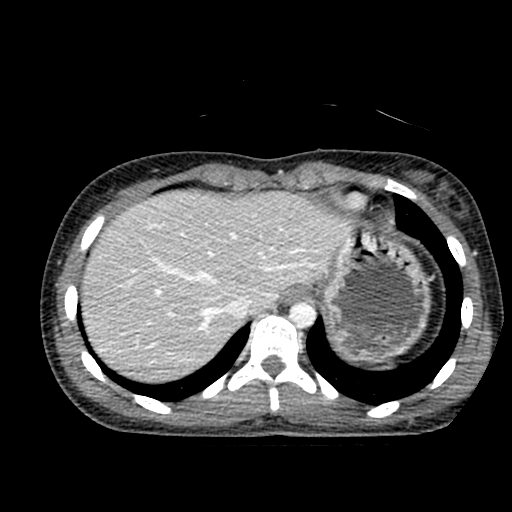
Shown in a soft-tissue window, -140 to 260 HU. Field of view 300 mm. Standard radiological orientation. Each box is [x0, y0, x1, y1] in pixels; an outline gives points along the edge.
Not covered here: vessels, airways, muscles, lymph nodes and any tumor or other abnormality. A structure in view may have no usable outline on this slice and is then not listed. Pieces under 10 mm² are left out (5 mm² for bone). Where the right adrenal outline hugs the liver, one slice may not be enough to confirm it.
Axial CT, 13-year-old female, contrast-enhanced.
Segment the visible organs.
Spinal canal: outline 271,355 279,356 286,364 285,367 275,375 269,374 261,365 262,360 265,357. Right lung at outline 243,328 248,329 247,338 228,368 201,389 178,399 158,399 143,393 137,393 113,379 108,373 108,371 111,371 124,380 144,386 154,387 172,384 195,374 208,365 223,350 234,335. Left lung at outline 396,196 414,204 429,219 457,265 461,278 459,330 443,364 420,388 386,401 362,401 335,387 312,362 307,342 317,321 321,322 329,351 342,364 360,372 384,373 398,370 423,356 439,338 448,310 444,272 434,253 421,239 398,225. Heart at outline 355,190 362,192 367,197 367,209 361,214 353,214 343,211 336,205 334,200 334,194 337,191 345,195; outline 381,208 389,208 392,210 395,219 394,224 381,224 376,221 374,216 375,213 378,209. Esophagus: outline 291,288 306,289 312,291 313,303 301,299 297,300 290,305 281,304 279,300 279,294 282,291. Right breast: [96, 184, 115, 201]. Left breast at outline 411,168 433,172 449,181 466,201 471,212 469,220 466,222 458,222 446,215 426,191 405,177 404,174. Liver at outline 173,190 220,199 235,199 265,191 291,192 340,214 345,219 347,232 341,244 333,249 332,262 326,273 314,283 297,281 282,288 277,295 277,305 272,309 249,315 252,304 249,295 234,297 224,304 219,309 221,313 245,321 205,363 170,381 139,381 114,370 94,350 81,313 84,271 97,238 116,217 139,202. Spleen at [350, 363, 359, 367]; [368, 364, 397, 369]. Stomach at outline 355,227 405,243 422,264 429,280 430,304 425,329 409,349 391,360 346,361 332,347 326,331 318,295 330,273 337,248. Bones: outline 71,285 75,288 77,292 76,311 74,318 72,320 66,316 64,305 65,293; outline 99,216 103,217 103,223 91,243 83,250 81,248 81,240 84,232 88,226; outline 83,351 87,352 95,361 100,369 104,381 94,376 83,364 81,359; outline 135,395 145,396 157,400 170,410 168,413 165,414 149,410 135,400; [202, 375, 226, 398]; outline 262,315 264,318 266,315 281,317 292,325 298,334 301,334 298,338 301,347 297,352 297,364 314,382 316,389 313,393 291,381 274,382 259,378 254,378 232,391 228,388 228,383 233,375 250,359 251,350 248,344 251,339 252,326 262,319 with a hole 270,354 277,354 286,365 274,380 260,365 261,361; [269, 388, 279, 410]; [316, 374, 337, 399]; outline 394,401 398,403 398,406 390,414 382,417 373,417 368,414 368,412 373,408; [385, 179, 415, 198]; outline 452,358 455,360 453,371 438,386 433,388 431,386 434,382 435,377 443,366; outline 450,236 455,238 462,247 465,256 465,263 463,265 461,265 456,260 448,246 447,239; outline 467,297 472,302 473,313 469,325 465,327 462,323 461,308 464,299. The skin surface is at outline 317,148 395,151 421,156 453,173 475,199 499,275 503,321 482,375 455,416 444,427 423,428 411,434 180,436 104,427 77,409 52,374 40,331 40,288 46,259 60,221 77,194 109,168 149,154 203,150 272,159.